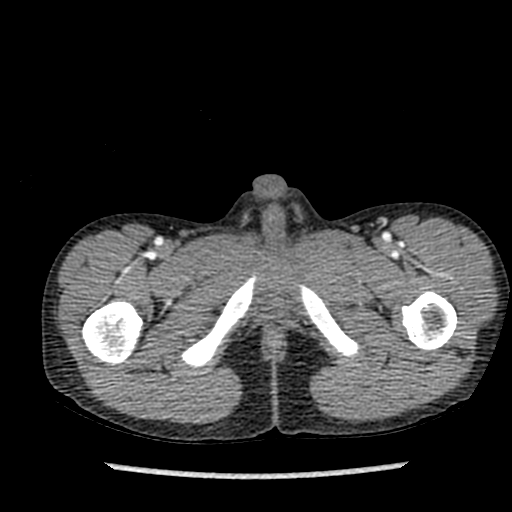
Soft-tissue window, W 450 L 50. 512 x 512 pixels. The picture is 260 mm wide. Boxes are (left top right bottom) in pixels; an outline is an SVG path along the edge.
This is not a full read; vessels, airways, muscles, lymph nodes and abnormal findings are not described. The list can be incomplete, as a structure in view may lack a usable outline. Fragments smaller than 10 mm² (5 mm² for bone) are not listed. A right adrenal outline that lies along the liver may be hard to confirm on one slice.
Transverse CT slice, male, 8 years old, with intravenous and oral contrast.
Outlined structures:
Rectum: outline M274 307L279 308L284 315L283 325L279 329L275 330L268 329L265 326L263 319L264 312L268 308Z. Skeleton at outline M116 301H124L130 304L141 319L142 324L130 353L123 361L112 364L101 360L93 354L86 345L82 329L86 320L96 310Z; outline M251 278H254V280L252 284L250 303L243 315L239 317L223 335L221 342L216 347L211 358L204 364L198 366L187 363L183 359L182 354L188 348L203 339L213 329L229 299Z; outline M305 287L311 290L322 301L338 327L357 344V349L353 353L348 356L338 351L317 327L308 313L302 299V289Z; outline M427 291H431L444 298L454 309L457 320L455 329L447 341L433 349L418 347L409 338L407 329L402 323V307L410 305Z. Outer skin contour at outline M267 175L279 177L290 184L319 212L329 217H341L384 204L426 202L448 206L465 214L486 233L510 275V299L489 359L470 393L447 411L392 433L350 438L267 433L234 443H174L145 438L85 411L61 394L48 379L43 364L41 308L48 273L64 244L90 222L115 214L147 213L194 221L213 220L226 212L257 179Z.